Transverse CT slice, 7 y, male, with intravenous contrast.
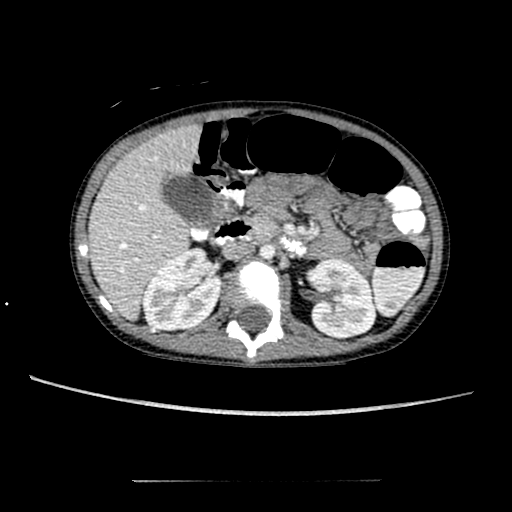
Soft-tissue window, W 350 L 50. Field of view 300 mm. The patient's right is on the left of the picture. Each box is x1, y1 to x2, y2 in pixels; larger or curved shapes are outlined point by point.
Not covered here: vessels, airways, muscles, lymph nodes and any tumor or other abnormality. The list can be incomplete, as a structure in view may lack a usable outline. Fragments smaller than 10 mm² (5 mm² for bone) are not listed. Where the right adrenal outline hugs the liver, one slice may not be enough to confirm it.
Structures:
The liver is at outline [197, 123, 201, 124, 201, 129, 189, 172, 167, 173, 159, 186, 161, 201, 185, 223, 188, 244, 155, 269, 143, 287, 137, 317, 127, 319, 109, 301, 92, 268, 88, 243, 92, 207, 107, 175, 126, 154, 159, 134]; about 42.8 cm² on this slice. Right kidney at outline [197, 248, 205, 253, 213, 266, 214, 275, 220, 280, 219, 295, 212, 310, 202, 321, 188, 328, 161, 330, 151, 326, 146, 320, 143, 306, 144, 292, 150, 280, 171, 259]; about 16.2 cm² on this slice. The gallbladder is at x1=162 y1=176 x2=212 y2=229; about 6.6 cm² on this slice. Large intestine at outline [274, 113, 293, 113, 323, 120, 348, 134, 379, 143, 403, 166, 402, 180, 381, 197, 362, 199, 341, 191, 323, 175, 271, 171, 243, 174, 225, 166, 223, 169, 230, 177, 245, 182, 242, 207, 214, 223, 205, 239, 194, 241, 190, 228, 204, 231, 212, 223, 214, 211, 209, 186, 191, 174, 204, 122]; outline [393, 240, 406, 240, 416, 244, 422, 250, 427, 263, 423, 278, 415, 293, 395, 315, 385, 317, 376, 308, 371, 280, 378, 250, 386, 242]; about 56.1 cm² on this slice. The duodenum is at outline [235, 216, 244, 217, 256, 227, 270, 234, 285, 234, 299, 239, 307, 248, 306, 253, 296, 257, 290, 255, 274, 243, 253, 244, 242, 239, 231, 240, 223, 244, 211, 243, 209, 237, 212, 229, 218, 223]; about 6.1 cm² on this slice. Spinal canal at x1=238 y1=305 x2=268 y2=330. The small intestine is at outline [268, 174, 320, 177, 338, 192, 355, 200, 376, 200, 401, 184, 410, 186, 421, 198, 430, 238, 429, 253, 427, 255, 418, 243, 407, 237, 386, 240, 375, 249, 368, 277, 342, 257, 310, 258, 309, 243, 322, 231, 316, 217, 302, 207, 296, 207, 292, 215, 280, 223, 272, 213, 246, 206, 250, 179]; about 32.6 cm² on this slice. The pancreas is at x1=253 y1=212 x2=278 y2=231; about 1.2 cm² on this slice. Left kidney at outline [329, 259, 342, 259, 349, 262, 369, 284, 375, 318, 370, 328, 362, 333, 334, 337, 320, 331, 312, 322, 312, 308, 319, 302, 330, 300, 332, 295, 314, 288, 309, 283, 306, 273]; about 13.8 cm² on this slice. Skeleton at x1=79 y1=245 x2=87 y2=255; x1=100 y1=296 x2=111 y2=310; outline [254, 261, 271, 268, 277, 276, 277, 298, 280, 305, 279, 324, 283, 334, 276, 341, 267, 341, 257, 347, 255, 354, 250, 357, 247, 354, 248, 349, 245, 345, 239, 339, 228, 335, 227, 327, 231, 321, 235, 321, 253, 341, 267, 329, 272, 319, 272, 311, 257, 299, 248, 297, 244, 291, 245, 288, 241, 285, 240, 271]. The outer skin contour is at outline [226, 100, 300, 103, 351, 114, 384, 131, 426, 170, 445, 210, 449, 228, 449, 262, 435, 304, 401, 344, 385, 353, 338, 365, 213, 365, 140, 353, 116, 339, 95, 316, 78, 287, 69, 249, 72, 207, 86, 173, 113, 141, 133, 127, 172, 110].